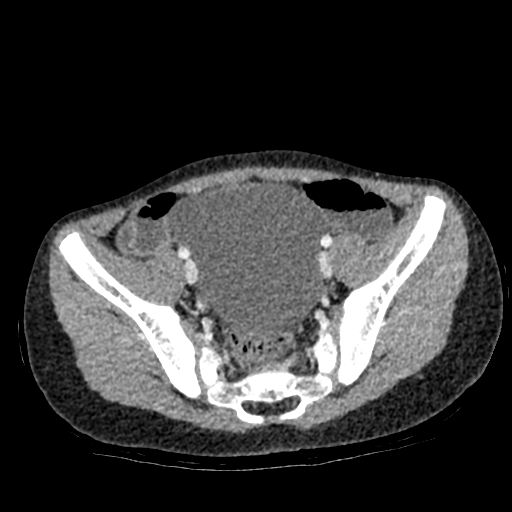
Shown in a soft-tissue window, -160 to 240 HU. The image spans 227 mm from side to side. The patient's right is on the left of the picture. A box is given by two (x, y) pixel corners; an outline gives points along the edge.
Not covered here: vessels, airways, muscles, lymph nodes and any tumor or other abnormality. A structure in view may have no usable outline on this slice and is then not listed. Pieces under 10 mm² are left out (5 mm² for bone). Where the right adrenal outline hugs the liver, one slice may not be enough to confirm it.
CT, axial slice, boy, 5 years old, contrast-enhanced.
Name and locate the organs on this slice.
| Structure | Location |
|---|---|
| Small intestine | outline (164, 190) (172, 191) (179, 196) (164, 216) (164, 226) (169, 234) (171, 247) (166, 251) (145, 256) (134, 256) (126, 253) (116, 241) (117, 231) (140, 203); outline (334, 177) (357, 180) (384, 199) (394, 221) (390, 232) (377, 240) (366, 239) (350, 229) (330, 232) (328, 214) (303, 191) (301, 185) (306, 181) |
| Large intestine | (224, 331)-(294, 361) |
| Urinary bladder | outline (258, 181) (280, 182) (299, 190) (325, 215) (326, 226) (318, 250) (322, 289) (312, 310) (293, 328) (279, 333) (246, 334) (228, 328) (206, 304) (198, 289) (200, 269) (188, 248) (168, 229) (166, 219) (174, 204) (182, 198) |
| Skeleton | outline (73, 232) (79, 235) (95, 260) (118, 283) (144, 301) (169, 306) (178, 316) (179, 324) (194, 348) (194, 372) (200, 388) (195, 397) (185, 394) (170, 381) (149, 342) (139, 335) (143, 332) (137, 323) (83, 280) (65, 259) (59, 246); outline (321, 334) (330, 335) (336, 351) (333, 368) (328, 373) (321, 373) (330, 379) (331, 389) (322, 399) (309, 403) (296, 418) (280, 417) (299, 405) (302, 399) (297, 394) (271, 401) (242, 400) (239, 404) (242, 409) (250, 415) (260, 416) (260, 423) (244, 421) (233, 408) (209, 401) (209, 387) (201, 377) (199, 365) (203, 348) (209, 349) (219, 358) (219, 365) (228, 383) (239, 383) (265, 369) (281, 370) (303, 379) (305, 376) (320, 373) (314, 347); outline (426, 196) (435, 196) (445, 204) (436, 237) (422, 260) (392, 296) (367, 364) (352, 382) (345, 384) (338, 379) (341, 358) (339, 328) (344, 315) (344, 302) (354, 290) (377, 279) (396, 257) (420, 217) |
| Outer skin contour | outline (258, 150) (310, 152) (366, 170) (432, 179) (456, 191) (481, 223) (493, 249) (501, 279) (501, 322) (483, 370) (455, 402) (424, 423) (396, 435) (336, 449) (243, 459) (199, 458) (117, 447) (80, 432) (64, 420) (45, 398) (33, 375) (24, 340) (26, 289) (45, 236) (65, 216) (145, 187) (183, 165) (211, 156) |